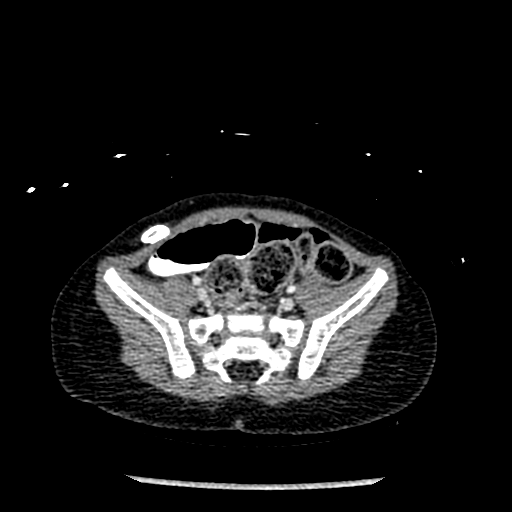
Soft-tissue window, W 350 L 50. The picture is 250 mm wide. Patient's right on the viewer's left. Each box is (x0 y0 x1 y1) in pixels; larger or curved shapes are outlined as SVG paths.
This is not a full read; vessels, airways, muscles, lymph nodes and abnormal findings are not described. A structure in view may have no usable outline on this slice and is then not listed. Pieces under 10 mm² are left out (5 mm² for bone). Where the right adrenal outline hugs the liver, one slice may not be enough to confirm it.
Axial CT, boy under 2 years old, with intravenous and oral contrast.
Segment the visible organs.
Small intestine: outline M231 217L298 227L318 226L331 239L316 245L312 234L304 232L294 240L273 239L261 243L242 258L233 254L219 255L199 271L156 277L147 270L146 263L151 253L169 236L191 226Z
Large intestine: outline M305 233L311 235L315 246L333 241L347 251L353 266L347 280L328 285L294 270L277 293L259 296L247 291L236 302L224 307L211 300L203 278L208 266L218 257L232 255L243 259L262 244L274 240L293 242Z
Skeleton: outline M110 268H113L118 276L141 298L178 321L184 336V346L194 368V371L189 376L182 378L174 373L161 333L147 318L119 297L104 279L106 271Z; outline M217 314H219L223 320L221 329L213 330L207 336V339L203 343H198L191 336L190 328L188 325L189 321L191 319L208 318Z; outline M231 337L259 338L263 340L272 351H277L278 354H281V349L284 348L290 353L289 361L282 370L275 369L271 371L267 380L257 383L271 366L270 364L259 358L241 359L231 357L221 363V366L230 380L225 381L217 371L209 369L206 365L207 363L203 359L205 354L211 352L213 349L216 351Z; (228 315 263 331); (269 316 303 346); outline M378 268L386 273L387 279L375 295L357 313L336 329L328 340L314 371L309 377L302 379L298 374L299 362L302 352L306 347L313 321L332 312L355 295Z
Outer skin contour: outline M209 192L292 198L372 236L396 254L427 297L437 337L431 375L411 404L387 418L342 431L264 436L150 427L105 413L65 391L52 362L50 327L54 304L68 279L88 257L135 221L183 198Z